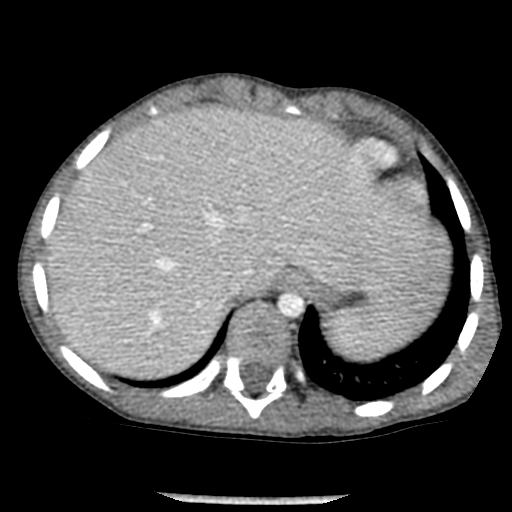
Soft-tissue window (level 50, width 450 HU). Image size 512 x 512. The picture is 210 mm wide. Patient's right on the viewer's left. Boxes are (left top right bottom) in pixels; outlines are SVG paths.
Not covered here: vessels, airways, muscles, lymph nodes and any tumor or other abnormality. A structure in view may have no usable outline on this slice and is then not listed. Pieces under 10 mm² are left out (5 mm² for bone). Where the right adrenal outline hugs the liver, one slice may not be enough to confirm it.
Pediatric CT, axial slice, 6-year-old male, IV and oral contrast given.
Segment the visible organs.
| Label | Position |
|---|---|
| Vertebral canal | (241 360 270 390) |
| Right lung | (175 355 208 379) |
| Left lung | outline M311 311L315 314L316 325L321 340L329 354L339 362V367L333 373L335 377L327 386L319 383L310 376L304 365L300 351V330L306 315Z; outline M457 276L463 278L468 285L465 317L454 343L442 361L428 374L410 384L393 386L384 376L375 379L365 377L363 373L367 368L377 366L407 350L434 326L450 300Z; (438 198 459 237); area 9.7 cm² |
| Heart | outline M350 124L374 128L396 140L414 156L421 169L427 191L428 210L425 213L416 214L404 209L389 199L373 183L345 140L344 130Z; area 7.1 cm² |
| Esophagus | (284 268 307 285) |
| Liver | outline M200 104L234 106L276 118L303 119L331 130L345 144L375 192L407 214L438 223L445 231L450 250L434 253L397 281L365 293L338 289L313 275L302 264L288 262L261 293L241 296L232 302L202 355L184 369L165 377L136 379L92 364L65 340L50 304L48 264L59 215L81 174L111 143L150 120Z; area 112.4 cm² |
| Spleen | outline M443 253L447 254L450 263L447 287L435 315L416 336L393 351L363 359L346 357L330 345L325 328L331 317L397 284Z; area 11.6 cm² |
| Bone | (33 263 47 310); (41 195 59 238); outline M62 346L69 349L86 363L99 376L108 389L106 390L94 385L79 374L64 357L61 351Z; (76 130 109 168); (151 107 156 113); outline M213 360H216L219 363V369L204 389L190 395L180 397H166L162 394L167 390L174 388L197 376Z; outline M231 357L240 359L238 364V372L243 384V388L239 392L242 396L251 400H258L270 394L271 393L267 390L266 387L275 372L279 368L282 369L285 388L281 392V395L265 405L260 411L259 415L255 418L250 415L248 410L224 384L228 369L227 361Z; (286 106 299 113); (298 372 302 379); (355 401 392 416); (422 364 451 394); (448 179 470 229); (458 313 477 351); (471 255 483 300) |
| Body surface (skin) | outline M222 72L248 74L291 86H337L368 92L407 111L437 140L483 218L499 299L500 322L495 344L475 386L460 403L437 415L349 439L281 441L178 433L137 423L114 413L76 386L46 355L21 305L17 265L26 226L48 181L91 132L134 101L178 80Z |